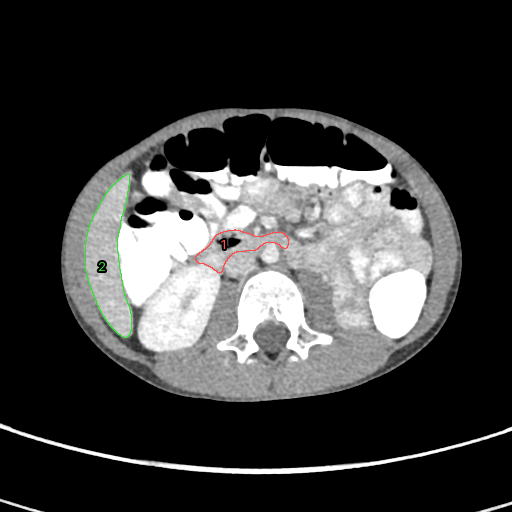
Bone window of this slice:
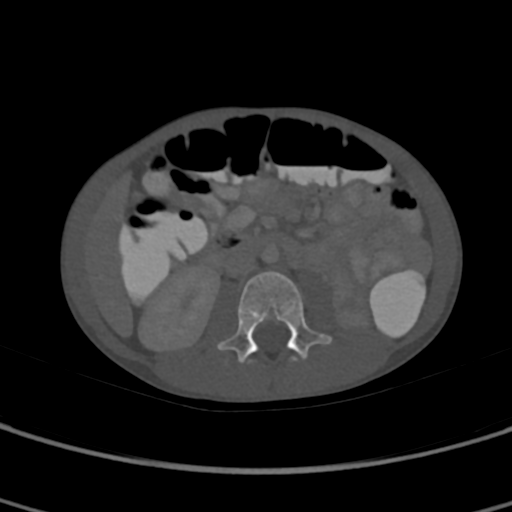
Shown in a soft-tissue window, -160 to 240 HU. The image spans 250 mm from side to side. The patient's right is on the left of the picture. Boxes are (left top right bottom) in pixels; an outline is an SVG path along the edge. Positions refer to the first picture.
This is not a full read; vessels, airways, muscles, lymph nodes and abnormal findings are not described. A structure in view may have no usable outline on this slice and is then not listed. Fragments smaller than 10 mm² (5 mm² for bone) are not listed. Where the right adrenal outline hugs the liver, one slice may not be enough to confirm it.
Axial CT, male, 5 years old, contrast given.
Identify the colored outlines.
1: duodenum
2: liver
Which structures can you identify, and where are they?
The liver is at outline M125 174H129V185L117 237V251L123 290L131 313V331L127 337L118 334L102 315L85 271V241L90 221L105 193Z. The large bowel is at outline M254 112L314 118L358 134L393 162L399 178L383 185L357 179L336 188L296 185L265 173L245 185L211 180L213 191L202 195L211 208L208 243L193 256L192 261L177 267L140 307H133L126 295L122 276L119 236L126 205L148 160L159 144L172 134L228 116Z; outline M407 268H413L424 276L426 281L425 297L414 326L405 335L390 338L381 333L372 320L368 299L369 291L373 284L382 277Z. Right kidney at outline M186 265H205L219 275V289L209 317L201 334L189 347L150 349L140 341L137 331L146 303L176 270Z. The duodenum is at outline M234 229L255 236H262L278 231L282 232L288 238V245L286 248H283L274 242H266L255 250L237 251L227 259L222 271L219 273L211 267L203 263H198L195 260V256L210 243L216 234Z. The small bowel is at outline M263 174L303 188L340 189L356 181L377 186L402 182L420 205L423 233L433 251L429 273L425 275L415 267L407 266L380 276L369 286L366 294L371 327L340 329L335 323L327 279L316 269H295L284 259L291 239L306 244L330 231L323 214L322 197L309 198L295 221L263 212L244 228H227L211 234L209 222L213 208L204 196L214 193L212 182L247 186Z. The bone is at outline M267 271L279 272L293 282L301 295L303 317L307 326L315 332L330 336V343L311 345L303 359L286 346L291 335L290 330L283 321L276 319L271 306L268 309L270 317L260 322L252 334L258 349L242 363L238 361L235 350L218 349L217 345L221 341L230 338L237 331V309L245 286L254 276Z. Body surface (skin): outline M226 108L252 111L293 108L342 118L402 148L435 181L457 226L461 273L447 318L433 338L412 357L370 381L343 391L311 397L232 403L186 397L152 385L113 361L84 332L66 298L60 265L66 220L79 192L101 166L143 138L193 114Z.